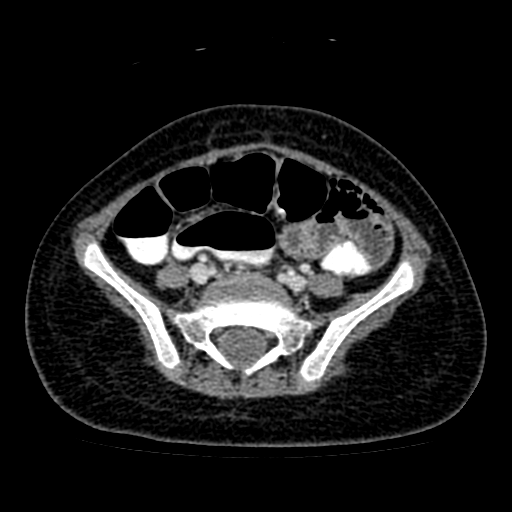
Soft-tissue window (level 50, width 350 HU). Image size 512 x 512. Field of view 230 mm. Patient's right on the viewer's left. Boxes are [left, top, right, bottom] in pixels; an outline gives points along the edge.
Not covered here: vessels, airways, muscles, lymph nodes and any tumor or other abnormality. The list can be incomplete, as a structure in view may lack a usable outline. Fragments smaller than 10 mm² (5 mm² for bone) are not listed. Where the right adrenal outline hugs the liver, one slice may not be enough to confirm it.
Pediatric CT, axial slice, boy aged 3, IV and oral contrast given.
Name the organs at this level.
Small intestine and large intestine.
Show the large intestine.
Outline 253,151 267,152 278,160 285,156 296,159 323,174 327,181 325,200 310,218 288,223 273,207 263,216 272,223 277,238 273,255 265,266 222,262 208,251 200,251 181,261 175,259 172,240 180,230 208,214 237,209 213,200 196,211 173,213 167,252 157,265 142,265 133,260 114,235 112,220 116,213 151,181 179,168 192,165 211,167 217,162; [320, 240, 370, 276]; 35.6 cm².
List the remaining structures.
- Small intestine: outline 329,173 342,174 356,181 383,205 389,216 394,233 393,252 375,269 352,238 342,239 311,260 293,259 280,246 278,235 283,224 302,224 322,209 329,192; 12.2 cm²
- Bones: outline 92,244 97,246 108,265 120,279 157,308 163,327 177,354 178,362 172,367 166,366 159,359 151,334 136,308 123,294 85,264 86,251; outline 239,302 275,304 289,311 296,319 311,324 319,322 321,325 307,331 295,351 277,357 247,373 246,370 280,343 274,331 243,324 213,327 207,337 231,366 226,367 204,349 189,343 181,328 166,311 171,308 180,310 185,315 210,306 215,308 219,304; outline 403,263 407,263 411,269 411,286 358,321 335,349 321,375 307,380 301,373 304,362 316,349 332,321 359,308 377,295
- Skin surface: outline 240,103 311,108 352,124 395,155 439,208 471,274 486,328 486,353 479,378 460,408 444,422 408,437 362,445 303,449 177,445 90,427 64,411 43,386 28,350 24,310 32,261 55,216 85,183 153,131 197,110